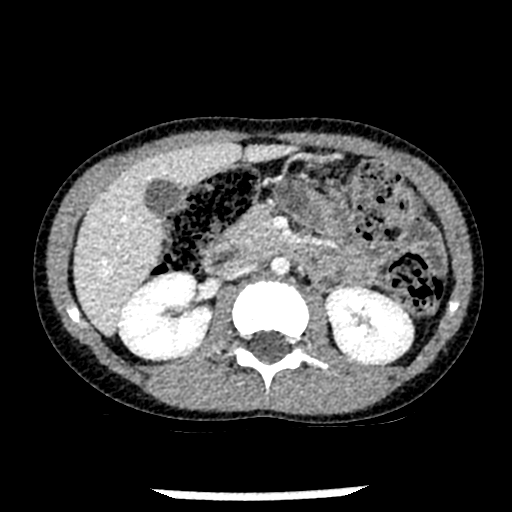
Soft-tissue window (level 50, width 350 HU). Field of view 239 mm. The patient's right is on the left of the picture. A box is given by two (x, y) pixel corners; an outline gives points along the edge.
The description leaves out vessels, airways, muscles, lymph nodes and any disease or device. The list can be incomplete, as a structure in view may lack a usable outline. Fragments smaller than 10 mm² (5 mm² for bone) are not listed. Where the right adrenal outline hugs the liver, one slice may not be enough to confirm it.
CT, axial slice, boy, 7 years old, with intravenous contrast.
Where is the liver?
Outline (213, 141) (235, 143) (243, 148) (251, 144) (297, 148) (280, 157) (259, 162) (240, 156) (235, 162) (206, 174) (192, 185) (182, 185) (164, 176) (150, 177) (143, 186) (141, 199) (145, 212) (161, 222) (157, 257) (146, 276) (123, 300) (114, 333) (110, 337) (104, 335) (83, 310) (74, 285) (76, 241) (86, 214) (99, 195) (134, 164) (157, 154); area 28.1 cm².
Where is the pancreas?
Outline (257, 204) (260, 204) (267, 209) (271, 223) (283, 239) (283, 242) (265, 249) (257, 250) (240, 241) (220, 241) (224, 231); area 3.6 cm².
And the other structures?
- Right kidney: outline (176, 271) (187, 272) (196, 280) (195, 293) (187, 308) (206, 304) (212, 308) (211, 319) (200, 345) (193, 352) (177, 359) (145, 359) (133, 353) (120, 336) (120, 312) (128, 297) (140, 286); area 13.5 cm²
- Gallbladder: (143, 178)-(181, 219); area 2.8 cm²
- Large bowel: outline (238, 164) (257, 170) (257, 200) (227, 225) (218, 242) (204, 253) (201, 260) (204, 277) (199, 279) (189, 271) (180, 269) (148, 277) (160, 255) (164, 224) (182, 203) (184, 189) (195, 186) (215, 172); outline (370, 158) (380, 158) (395, 167) (426, 205) (405, 238) (397, 245) (381, 250) (367, 249) (351, 235) (352, 209) (348, 183) (356, 167); outline (404, 250) (414, 250) (422, 254) (443, 279) (444, 293) (441, 302) (436, 313) (429, 318) (413, 316) (391, 295) (374, 284) (375, 269) (388, 258); area 32.5 cm²
- Duodenum: (203, 243)-(316, 273); area 4.6 cm²
- Small bowel: outline (285, 177) (321, 187) (345, 186) (350, 210) (350, 237) (367, 251) (396, 248) (404, 242) (416, 221) (420, 218) (429, 220) (440, 232) (445, 245) (446, 274) (442, 275) (424, 253) (409, 247) (392, 253) (374, 266) (371, 286) (343, 284) (329, 291) (318, 291) (308, 276) (319, 261) (316, 248) (339, 250) (346, 242) (340, 236) (321, 233) (296, 221) (280, 209) (273, 190); area 16.0 cm²
- Left kidney: outline (350, 286) (363, 287) (389, 298) (409, 317) (414, 331) (411, 345) (405, 353) (389, 363) (368, 365) (346, 355) (339, 348) (332, 333) (326, 298) (333, 290); area 11.4 cm²
- Bone: (69, 308)-(79, 320); outline (257, 282) (286, 284) (294, 288) (302, 298) (307, 308) (307, 324) (297, 338) (275, 329) (261, 329) (248, 334) (243, 334) (238, 330) (232, 316) (234, 304) (248, 285); outline (238, 349) (248, 351) (260, 362) (268, 365) (278, 362) (295, 350) (299, 350) (312, 359) (324, 364) (324, 366) (303, 360) (294, 368) (284, 368) (279, 370) (272, 376) (271, 380) (267, 384) (262, 375) (255, 368) (247, 365) (242, 365) (238, 362) (236, 356) (236, 350); (452, 303)-(456, 308)
- Body surface (skin): outline (202, 116) (327, 117) (361, 122) (418, 147) (453, 179) (471, 210) (479, 234) (483, 256) (481, 305) (473, 331) (461, 353) (420, 397) (390, 413) (340, 426) (316, 426) (271, 418) (184, 421) (145, 413) (108, 397) (79, 376) (60, 356) (42, 325) (33, 282) (36, 239) (53, 197) (79, 165) (110, 144) (150, 126)